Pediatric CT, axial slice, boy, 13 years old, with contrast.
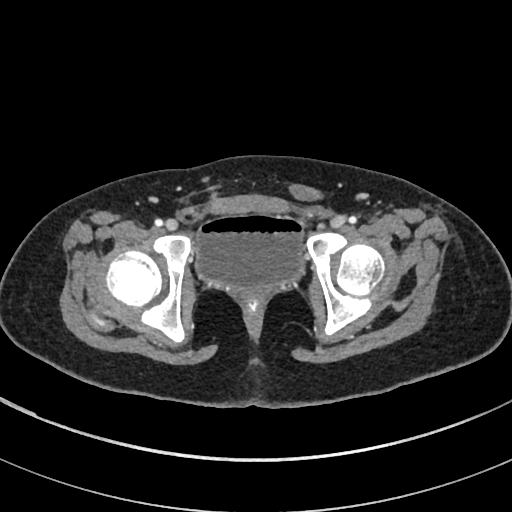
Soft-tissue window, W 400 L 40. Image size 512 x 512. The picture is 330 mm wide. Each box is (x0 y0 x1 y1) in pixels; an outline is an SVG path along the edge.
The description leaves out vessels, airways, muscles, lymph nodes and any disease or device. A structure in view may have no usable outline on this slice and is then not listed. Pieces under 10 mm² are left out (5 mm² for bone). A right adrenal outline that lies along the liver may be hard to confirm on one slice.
Anatomy:
Bladder at outline M238 214L290 217L301 222L304 269L300 277L272 287L245 289L208 281L197 274L194 262L198 227L212 218Z. Rectum at (244 296 262 317). Gonad: (289 184 319 201). The head of the right femur is at (94 316 104 324); (107 251 160 305). The head of the left femur is at (337 246 383 294). Remaining bones: outline M163 236H184L189 239L190 243V251L183 265L181 278L179 317L184 336L180 341L173 340L161 330L148 325L142 320L143 313L159 305L170 292L167 259L154 248L155 241Z; outline M324 233L338 234L346 241L344 246L329 255L330 279L334 289L343 296L348 295L353 298L367 299L370 303L369 308L363 314L331 334L326 333L325 330L328 319L326 300L316 265L307 246V241L310 237Z. The body surface (skin) is at outline M254 154L313 158L390 174L458 208L484 232L510 266V332L483 358L448 373L376 395L325 405L279 409L202 407L106 391L69 377L32 357L1 331V271L27 234L53 209L94 188L135 174L189 168L223 158Z.